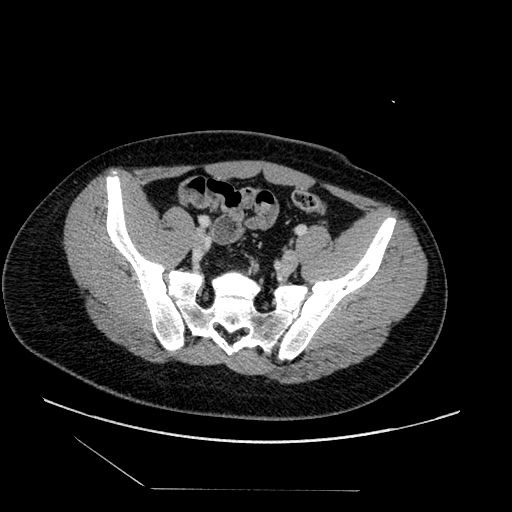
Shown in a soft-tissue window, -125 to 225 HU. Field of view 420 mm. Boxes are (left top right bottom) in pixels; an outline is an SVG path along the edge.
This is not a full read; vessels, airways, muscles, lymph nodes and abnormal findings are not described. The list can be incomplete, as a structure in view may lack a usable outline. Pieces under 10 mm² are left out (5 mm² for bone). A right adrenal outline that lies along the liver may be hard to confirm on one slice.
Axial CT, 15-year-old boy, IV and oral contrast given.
Anatomy:
Small intestine: outline M195 174L230 182L237 188L244 186L269 188L279 204L274 224L263 231L248 232L232 243L215 241L211 236V225L218 214L208 211L205 207L196 208L189 203L184 206L177 199L178 183Z; 29.4 cm²
Large intestine: (288 190 327 215); 4.9 cm²
Bones: outline M114 176L120 184L127 234L141 256L164 269L161 278L165 293L177 310L176 297L170 295L168 289L172 271L196 273L201 277L194 301L204 309L215 302L216 290L212 282L229 273L239 274L259 288L251 299L259 314L276 310L275 291L279 287L303 286L307 289L297 315L268 350L258 344L243 346L228 354L212 337L193 334L184 317L181 318L182 345L168 349L162 344L153 330L150 310L137 274L107 232L106 179Z with a hole M215 321L229 331L244 326L250 332L230 347L213 329Z; outline M388 218H393L395 223L377 271L364 284L346 294L334 306L298 354L292 358H280L283 339L301 315L305 302L313 293L312 287L315 283L338 279L349 273L364 256L380 226Z
Skin surface: outline M218 129L264 132L329 147L393 185L412 202L426 221L439 248L447 279L445 318L425 360L389 393L353 411L305 421L262 422L175 413L97 389L35 356L14 334L1 292V268L16 234L38 204L76 168L103 152L155 136Z